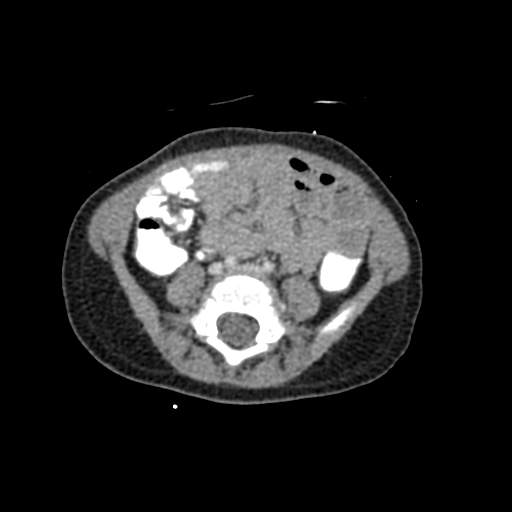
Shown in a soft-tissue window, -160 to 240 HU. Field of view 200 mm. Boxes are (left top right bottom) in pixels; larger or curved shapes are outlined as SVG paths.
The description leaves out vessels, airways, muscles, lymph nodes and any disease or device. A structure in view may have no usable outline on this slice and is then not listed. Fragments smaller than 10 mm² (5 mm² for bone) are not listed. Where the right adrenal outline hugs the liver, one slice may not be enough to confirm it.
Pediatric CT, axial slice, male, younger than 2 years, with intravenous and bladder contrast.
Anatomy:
- Small bowel: outline M262 149L305 158L345 177L360 191L371 215L363 255L353 256L330 247L310 276L285 273L280 256L267 250L247 258L222 255L203 262L192 251L196 234L204 221L201 213L179 239L170 234L161 218L136 216L134 213L139 197L163 174L186 164Z
- Large bowel: (134 216 189 278); (319 250 363 292)
- Bone: outline M236 275L255 278L268 289L271 297L270 305L284 331L276 341L269 343L264 351L245 357L232 365L206 340V335H200L196 331L192 319L205 307L206 301L213 297L214 287L227 277Z with a hole M230 312L247 314L258 322L256 342L252 346L235 350L217 336V319L222 314Z; (323 309 350 331)
- Body surface (skin): outline M214 127L297 131L329 137L360 156L398 200L420 248L422 287L410 339L400 357L383 374L355 388L323 396L253 404L218 402L122 376L94 358L81 343L67 313L62 280L65 246L77 212L94 191L116 175L181 136Z